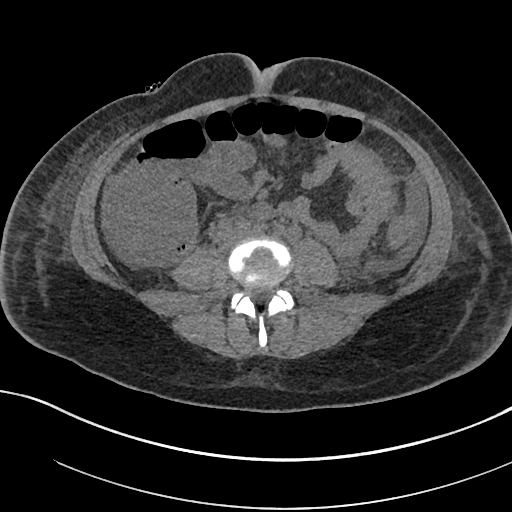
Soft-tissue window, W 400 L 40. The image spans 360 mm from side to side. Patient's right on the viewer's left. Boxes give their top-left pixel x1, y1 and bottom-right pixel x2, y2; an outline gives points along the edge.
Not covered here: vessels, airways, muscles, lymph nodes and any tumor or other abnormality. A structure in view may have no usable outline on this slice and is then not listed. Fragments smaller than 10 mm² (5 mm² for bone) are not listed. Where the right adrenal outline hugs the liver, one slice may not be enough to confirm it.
Axial CT, 15 y, girl.
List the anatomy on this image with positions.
- Large intestine: outline [187, 117, 200, 120, 208, 142, 205, 152, 188, 165, 196, 202, 195, 246, 183, 261, 170, 269, 162, 266, 132, 269, 112, 255, 101, 234, 100, 210, 107, 175, 117, 173, 133, 157, 144, 134]; x1=387 y1=214 x2=415 y2=249
- Small intestine: outline [254, 101, 294, 104, 362, 120, 364, 126, 359, 140, 385, 161, 396, 189, 393, 210, 379, 225, 377, 233, 371, 236, 364, 254, 340, 262, 325, 243, 298, 221, 278, 216, 267, 221, 245, 217, 248, 207, 255, 202, 265, 201, 276, 208, 281, 201, 290, 202, 302, 194, 312, 202, 309, 215, 319, 222, 331, 219, 340, 234, 359, 221, 345, 209, 354, 182, 340, 164, 320, 186, 305, 189, 301, 185, 302, 175, 311, 169, 312, 161, 326, 151, 322, 137, 308, 139, 291, 134, 288, 137, 291, 146, 279, 151, 289, 153, 290, 163, 280, 166, 275, 159, 278, 152, 263, 144, 262, 135, 256, 133, 251, 136, 249, 140, 257, 150, 258, 159, 254, 166, 241, 173, 249, 181, 255, 170, 266, 169, 270, 178, 248, 201, 231, 201, 207, 186, 194, 183, 190, 164, 201, 158, 210, 147, 204, 117, 220, 108]
- Bones: x1=229 y1=240 x2=292 y2=288; x1=232 y1=293 x2=254 y2=317; x1=259 y1=317 x2=266 y2=346; x1=268 y1=290 x2=293 y2=314
- Skin surface: outline [222, 52, 241, 54, 261, 66, 306, 56, 352, 64, 404, 94, 461, 151, 489, 189, 511, 229, 510, 334, 482, 363, 434, 387, 386, 401, 294, 413, 259, 413, 187, 405, 123, 387, 39, 349, 12, 326, 0, 306, 1, 227, 20, 187, 38, 161, 69, 130, 99, 108, 131, 94, 156, 90, 185, 64]